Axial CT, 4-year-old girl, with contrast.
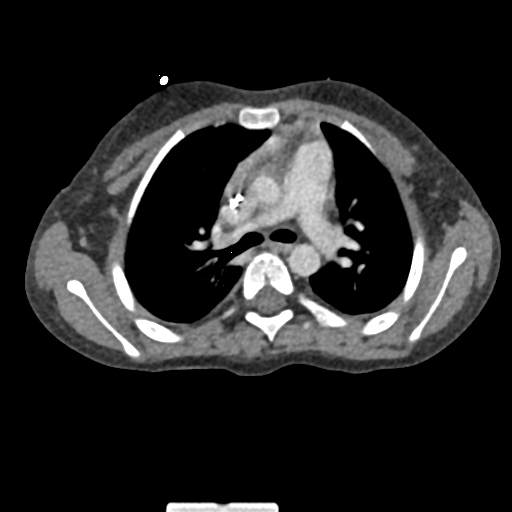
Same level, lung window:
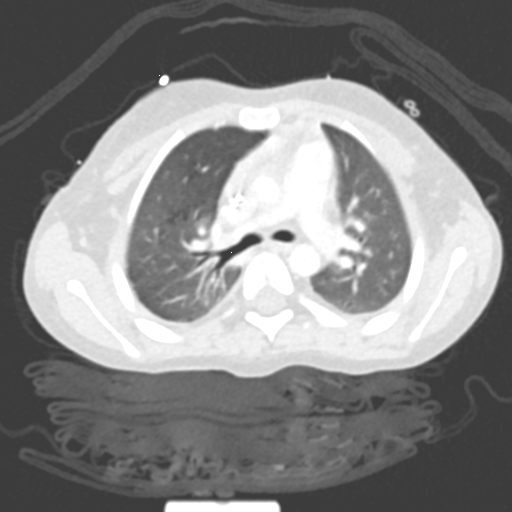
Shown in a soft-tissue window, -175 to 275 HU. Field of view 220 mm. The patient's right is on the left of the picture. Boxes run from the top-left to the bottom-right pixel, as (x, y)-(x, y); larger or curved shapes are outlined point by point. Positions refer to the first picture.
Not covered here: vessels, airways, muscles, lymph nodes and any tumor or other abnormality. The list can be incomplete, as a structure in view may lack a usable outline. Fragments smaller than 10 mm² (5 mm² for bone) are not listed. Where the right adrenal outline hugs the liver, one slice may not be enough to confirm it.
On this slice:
| Organ or tissue | Where |
|---|---|
| Right lung | outline (226, 124) (260, 130) (263, 140) (236, 164) (221, 193) (214, 221) (207, 229) (203, 226) (198, 228) (199, 237) (190, 246) (194, 250) (219, 252) (253, 232) (259, 234) (261, 240) (228, 261) (230, 266) (238, 267) (241, 272) (227, 293) (205, 315) (191, 322) (169, 321) (148, 310) (137, 299) (128, 281) (125, 255) (130, 229) (146, 188) (168, 153) (188, 135) (203, 128) |
| Heart | outline (279, 134) (316, 138) (324, 142) (331, 153) (334, 176) (331, 219) (336, 245) (327, 256) (308, 239) (294, 218) (256, 223) (224, 197) (238, 165) (266, 140) |
| Spinal canal | outline (265, 286) (269, 286) (275, 289) (282, 296) (283, 302) (281, 307) (272, 314) (264, 314) (260, 312) (255, 305) (255, 296) |
| Esophagus | (261, 240)-(292, 255) |
| Thymus | (274, 121)-(321, 138) |
| Left lung | outline (328, 124) (352, 136) (383, 169) (399, 201) (409, 235) (411, 258) (401, 288) (384, 305) (370, 311) (346, 311) (325, 299) (312, 285) (311, 278) (315, 274) (333, 265) (339, 272) (351, 272) (342, 279) (353, 279) (351, 290) (355, 293) (358, 290) (357, 279) (367, 265) (356, 260) (355, 256) (372, 254) (348, 230) (352, 228) (358, 235) (366, 231) (366, 223) (352, 213) (360, 199) (354, 195) (344, 211) (338, 201) (336, 153) (323, 129) |
| Skeleton | outline (70, 280) (77, 280) (83, 286) (86, 295) (95, 309) (116, 332) (136, 349) (138, 355) (134, 356) (127, 353) (120, 340) (98, 318) (89, 305) (80, 296) (71, 292) (67, 288) (67, 283); (112, 265)-(133, 310); outline (179, 130) (183, 133) (183, 136) (170, 147) (156, 166) (143, 189) (133, 214) (129, 218) (128, 215) (132, 200) (147, 170) (159, 151); outline (139, 319) (154, 322) (170, 331) (179, 339) (172, 342) (165, 342) (153, 339) (146, 335) (138, 327) (136, 320); outline (268, 108) (273, 108) (277, 112) (278, 119) (274, 124) (264, 127) (248, 127) (241, 123) (240, 113) (243, 110); outline (264, 253) (274, 255) (281, 261) (289, 276) (292, 290) (287, 294) (279, 291) (270, 283) (271, 279) (265, 272) (263, 274) (263, 285) (251, 298) (247, 298) (244, 295) (244, 277) (246, 271) (254, 258); outline (285, 310) (289, 310) (292, 313) (292, 316) (276, 330) (271, 339) (260, 327) (250, 322) (246, 318) (246, 315) (250, 312) (253, 312) (260, 317) (270, 318) (277, 316); (302, 299)-(345, 326); outline (344, 122) (347, 122) (356, 129) (362, 135) (369, 146) (351, 131) (342, 127) (342, 124); (363, 312)-(397, 334); outline (418, 242) (421, 243) (423, 248) (422, 270) (419, 281) (413, 293) (407, 300) (405, 300) (405, 288) (410, 274) (414, 250); outline (459, 247) (465, 249) (465, 258) (452, 272) (438, 304) (421, 329) (419, 336) (411, 340) (410, 336) (412, 332) (422, 322) (436, 300) (446, 278) (450, 265) (451, 256) (453, 252) |
| Outer skin contour | outline (190, 80) (270, 89) (312, 80) (339, 80) (374, 92) (414, 122) (467, 179) (499, 238) (499, 269) (495, 283) (482, 309) (467, 328) (446, 347) (418, 363) (359, 373) (303, 364) (259, 375) (210, 368) (138, 371) (95, 361) (55, 337) (34, 312) (26, 291) (28, 252) (42, 216) (104, 135) (129, 110) (169, 84) |